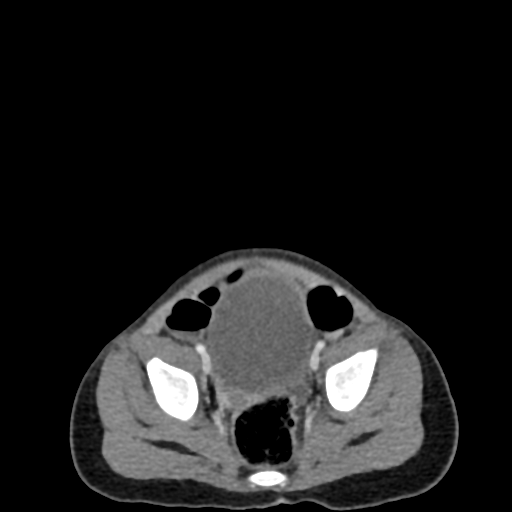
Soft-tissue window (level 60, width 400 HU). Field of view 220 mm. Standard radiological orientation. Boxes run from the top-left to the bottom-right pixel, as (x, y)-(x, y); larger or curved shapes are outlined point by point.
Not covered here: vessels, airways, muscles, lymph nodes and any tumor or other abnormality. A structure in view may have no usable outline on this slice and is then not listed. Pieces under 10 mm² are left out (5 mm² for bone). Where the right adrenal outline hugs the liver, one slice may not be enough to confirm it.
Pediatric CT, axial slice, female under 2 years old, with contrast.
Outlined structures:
The small intestine is at outline (238, 266) (245, 268) (244, 274) (223, 291) (199, 341) (183, 341) (170, 336) (164, 331) (162, 321) (173, 302) (200, 290); 4.8 cm². The large intestine is at (305, 283)-(355, 338); 3.9 cm². Urinary bladder at outline (258, 268) (288, 277) (299, 289) (310, 328) (310, 347) (305, 367) (291, 384) (262, 395) (251, 395) (230, 385) (215, 370) (208, 352) (207, 334) (214, 311) (227, 289) (250, 270); 18.9 cm². The rectum is at outline (282, 389) (292, 392) (297, 402) (294, 456) (291, 462) (282, 468) (247, 467) (237, 456) (231, 442) (231, 416) (253, 399); 8.2 cm². Gonad (ovary) at (222, 385)-(249, 409). The bones are at (147, 357)-(198, 420); (250, 471)-(284, 485); (326, 349)-(376, 411). Skin surface at outline (254, 246) (292, 250) (324, 264) (377, 306) (406, 324) (431, 349) (451, 391) (459, 429) (451, 463) (432, 487) (412, 497) (353, 511) (330, 510) (310, 501) (236, 511) (118, 501) (95, 491) (80, 476) (70, 451) (70, 416) (78, 387) (100, 351) (187, 270) (221, 252).